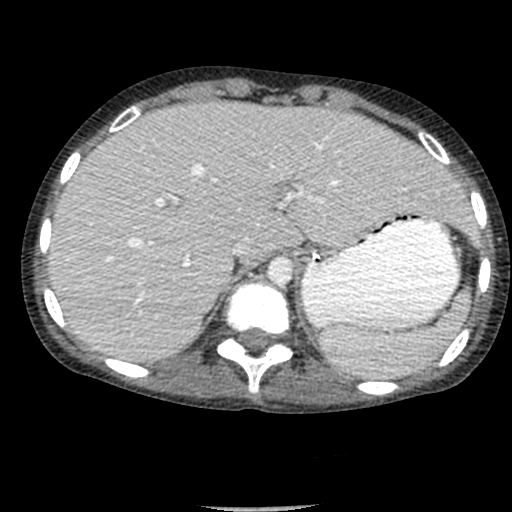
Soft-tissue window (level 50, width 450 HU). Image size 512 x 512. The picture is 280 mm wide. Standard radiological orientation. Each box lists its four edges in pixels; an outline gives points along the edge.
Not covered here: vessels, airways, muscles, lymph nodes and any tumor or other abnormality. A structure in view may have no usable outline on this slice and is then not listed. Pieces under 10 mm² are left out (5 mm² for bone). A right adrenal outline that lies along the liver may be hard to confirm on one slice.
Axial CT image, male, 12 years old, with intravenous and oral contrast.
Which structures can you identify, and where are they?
The liver is at outline (219, 100) (345, 109) (387, 126) (422, 148) (458, 182) (473, 212) (477, 226) (476, 241) (446, 219) (420, 211) (387, 217) (338, 245) (325, 245) (312, 239) (299, 240) (237, 261) (197, 334) (173, 355) (158, 361) (140, 362) (119, 359) (95, 349) (70, 326) (53, 283) (51, 237) (62, 195) (85, 158) (126, 126) (163, 108); about 191.4 cm² on this slice. Spinal canal: left=242, top=328, right=267, bottom=352. The stomach is at outline (404, 216) (440, 220) (454, 238) (460, 273) (443, 310) (427, 323) (404, 328) (312, 325) (302, 300) (302, 283) (310, 259) (337, 250) (382, 224); about 41.8 cm² on this slice. The spleen is at outline (465, 279) (469, 281) (470, 301) (461, 327) (434, 361) (414, 373) (394, 379) (362, 377) (339, 369) (320, 352) (318, 336) (328, 326) (395, 332) (431, 325) (448, 308); about 19.5 cm² on this slice. The skeleton is at left=40, top=219, right=51, bottom=252; outline (47, 289) (53, 292) (60, 306) (62, 318) (65, 322) (62, 326) (60, 326) (55, 321) (48, 311) (44, 298) (44, 293); left=60, top=152, right=79, bottom=182; left=106, top=359, right=147, bottom=377; outline (133, 106) (139, 112) (139, 115) (122, 128) (116, 131) (110, 131) (110, 128) (115, 120) (122, 113); outline (228, 339) (232, 339) (239, 344) (244, 349) (244, 354) (254, 359) (263, 357) (268, 349) (274, 345) (281, 345) (288, 348) (292, 354) (288, 359) (270, 365) (260, 376) (257, 391) (252, 392) (248, 387) (249, 378) (244, 368) (236, 361) (224, 357) (217, 350) (218, 346); left=228, top=284, right=288, bottom=333; left=358, top=381, right=396, bottom=394; outline (421, 132) (429, 135) (441, 146) (449, 160) (447, 163) (443, 163) (438, 160) (429, 152) (420, 139) (419, 134); outline (463, 330) (466, 330) (468, 332) (468, 337) (465, 345) (451, 361) (445, 365) (440, 365) (440, 362) (446, 350); left=471, top=192, right=486, bottom=226; left=479, top=258, right=490, bottom=291. Outer skin contour at outline (195, 66) (239, 66) (379, 84) (425, 104) (463, 138) (495, 192) (510, 232) (511, 253) (510, 299) (489, 351) (467, 377) (448, 389) (384, 405) (325, 413) (270, 413) (206, 409) (155, 399) (72, 371) (49, 353) (28, 316) (21, 277) (26, 222) (46, 172) (73, 133) (114, 95) (151, 76).